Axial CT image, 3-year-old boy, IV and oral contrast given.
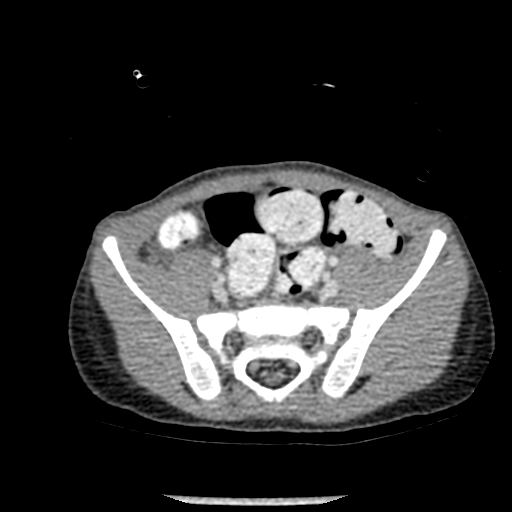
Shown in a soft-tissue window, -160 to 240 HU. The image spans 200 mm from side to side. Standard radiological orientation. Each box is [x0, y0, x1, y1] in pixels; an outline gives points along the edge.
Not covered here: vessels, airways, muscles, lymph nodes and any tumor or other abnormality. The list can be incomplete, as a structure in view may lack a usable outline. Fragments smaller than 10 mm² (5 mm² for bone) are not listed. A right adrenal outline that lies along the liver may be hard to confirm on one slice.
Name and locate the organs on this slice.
| Structure | Location |
|---|---|
| Large bowel | outline 275,184 304,186 317,192 346,187 366,194 389,213 405,235 402,256 392,262 361,247 347,245 327,257 323,273 311,291 287,299 268,285 254,299 242,301 229,289 223,250 205,233 192,244 175,251 166,251 159,245 156,238 158,228 165,216 179,205 223,191 |
| Bone | outline 109,236 115,238 125,269 136,285 166,313 189,322 197,344 209,356 217,373 220,390 211,399 199,396 193,389 187,380 180,355 171,335 153,312 131,290 116,269 102,245; outline 270,305 306,310 322,306 348,311 348,319 338,330 337,340 328,357 317,363 309,375 279,401 265,399 238,379 197,325 197,319 205,314 223,312 237,316 250,308 with a hole 236,324 245,343 245,349 238,356 221,343 225,332 with a hole 312,324 322,331 322,336 314,356 310,358 298,345 303,328 with a hole 259,356 289,357 300,365 301,371 283,388 274,391 264,388 244,371 246,363; outline 434,230 440,230 445,234 445,241 434,262 411,293 378,328 351,383 340,396 329,395 322,387 324,378 338,350 351,335 350,331 357,311 360,308 373,310 382,306 404,287 418,268 |
| Body surface (skin) | outline 279,161 307,161 334,168 440,212 456,225 485,286 494,325 487,363 472,390 460,402 430,415 344,433 244,434 153,422 105,403 85,385 72,358 68,317 84,256 99,224 111,214 198,172 223,166 |